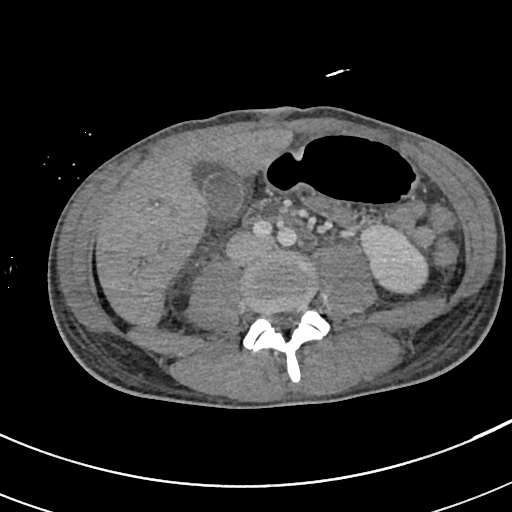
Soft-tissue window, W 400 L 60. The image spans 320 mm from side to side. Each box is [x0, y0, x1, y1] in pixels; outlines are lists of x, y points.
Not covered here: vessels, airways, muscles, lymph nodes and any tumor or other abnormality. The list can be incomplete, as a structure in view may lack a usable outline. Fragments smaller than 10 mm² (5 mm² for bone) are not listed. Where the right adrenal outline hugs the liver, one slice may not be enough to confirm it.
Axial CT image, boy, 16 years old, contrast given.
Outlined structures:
Liver: outline 271,128 290,130 291,141 253,175 241,175 212,159 201,159 191,165 189,173 207,216 205,229 168,283 158,321 151,327 144,327 122,318 108,301 100,282 96,236 106,209 128,174 141,161 166,150; area 63.9 cm². Gallbladder at [202, 171, 243, 218]; area 6.1 cm². Duodenum at outline 260,199 265,200 274,208 293,216 301,222 316,240 316,244 312,250 306,251 302,249 297,244 297,236 294,230 283,221 274,219 262,219 248,225 244,225 242,219 249,205 253,201; area 4.9 cm². The stomach is at outline 328,134 364,136 397,148 417,171 418,184 414,192 399,203 374,206 329,199 301,188 279,193 265,181 263,171 276,156 295,151 308,140; area 32.2 cm². Small bowel: outline 311,197 323,198 345,206 354,214 356,219 355,223 349,226 339,225 303,202 305,199; outline 415,200 422,200 424,202 426,206 426,212 423,216 419,217 415,221 414,225 416,227 428,227 434,236 433,241 426,247 420,247 416,245 398,229 389,224 385,218 385,212 388,208; area 8.7 cm². Left kidney: outline 373,224 385,224 394,228 422,255 427,265 427,274 425,281 419,288 407,293 399,293 385,288 377,281 360,240 364,229; area 12.7 cm². The large bowel is at [429, 203, 456, 232]; [432, 235, 457, 266]; area 4.9 cm². Bone at outline 307,311 315,311 328,324 329,329 320,339 304,341 295,350 295,357 300,372 300,378 295,382 288,373 287,356 284,351 272,347 254,351 248,349 243,342 252,324 258,319 264,319 269,322 274,331 279,333 284,342 287,343 291,339 294,330 298,327 301,317. Body surface (skin) at outline 282,106 331,106 369,116 439,142 476,170 495,198 505,236 503,290 497,313 485,337 463,361 441,375 397,389 327,403 256,409 191,405 124,393 92,376 64,343 56,327 48,295 50,243 58,219 75,190 107,160 168,126 231,110.